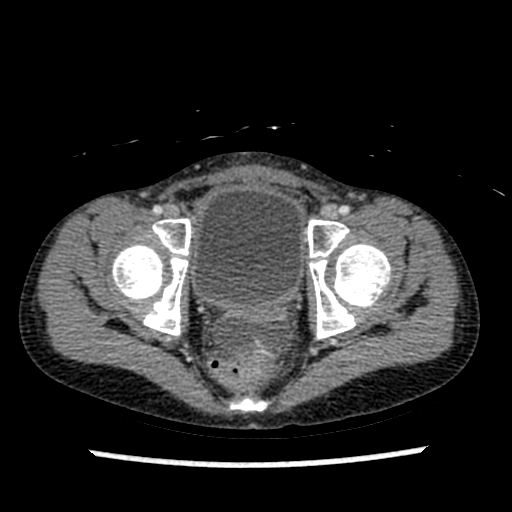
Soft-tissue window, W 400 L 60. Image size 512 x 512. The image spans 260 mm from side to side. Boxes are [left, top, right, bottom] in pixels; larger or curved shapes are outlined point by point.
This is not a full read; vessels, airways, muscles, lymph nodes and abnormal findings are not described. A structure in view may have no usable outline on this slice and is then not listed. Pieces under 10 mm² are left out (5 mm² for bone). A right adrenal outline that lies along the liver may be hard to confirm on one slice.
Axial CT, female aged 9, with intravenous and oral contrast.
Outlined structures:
Right femoral head: outline 135,246 144,246 153,251 158,257 161,267 158,287 149,295 142,297 130,297 126,295 117,285 113,273 114,263 119,254. Urinary bladder at outline 232,185 276,190 301,205 301,276 295,295 284,305 228,308 201,301 192,292 194,240 202,202 212,190. The rectum is at outline 253,346 267,351 274,358 277,368 273,377 263,387 247,392 231,392 221,387 209,371 207,365 208,359 213,355 230,355 238,350. The left femoral head is at outline 355,245 376,248 385,256 390,268 390,277 387,285 378,298 369,305 354,305 343,298 335,288 336,261 346,249. The other bones are at outline 173,257 178,257 187,261 187,267 184,273 180,292 180,332 178,335 169,334 151,328 143,322 146,315 154,310 154,303 162,298 164,289 173,279 172,265 170,262; outline 169,218 173,220 186,218 189,220 191,233 187,249 187,255 173,253 168,247 162,243 159,236 152,230 152,223 155,219 162,220; [230, 398, 266, 411]; outline 312,219 338,222 349,230 325,257 320,255 316,257 310,257 309,244 307,240 307,229 309,222; outline 320,260 326,260 323,276 326,286 335,296 337,301 349,314 353,316 355,322 353,327 324,338 318,338 316,334 316,295 314,280 309,266 311,262 314,263. The skin surface is at outline 244,151 295,158 347,184 394,194 426,210 447,229 471,273 480,312 475,349 458,375 420,399 364,417 273,431 227,431 177,424 110,405 62,386 33,363 20,337 18,305 30,263 50,230 68,213 94,198 151,184 212,155.